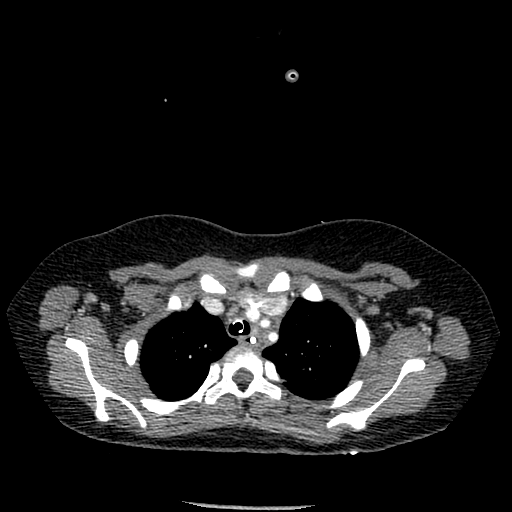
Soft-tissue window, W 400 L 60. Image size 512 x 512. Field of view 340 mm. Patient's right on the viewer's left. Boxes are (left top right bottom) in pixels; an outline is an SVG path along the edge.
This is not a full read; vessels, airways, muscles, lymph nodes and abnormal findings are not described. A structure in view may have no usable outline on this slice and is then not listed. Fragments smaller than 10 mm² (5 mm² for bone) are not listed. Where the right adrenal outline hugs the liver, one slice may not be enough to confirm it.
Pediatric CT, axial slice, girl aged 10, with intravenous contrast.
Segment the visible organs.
Right breast: outline M158 215L199 218L223 228L225 236L215 244L197 248L131 244L117 241L111 237L112 231L122 224Z
Right lung: outline M195 303L221 321L229 338V347L209 364L207 374L193 393L182 399H163L153 391L142 373V348L146 336L157 324L176 312L187 311Z
Spinal canal: (233 368 252 386)
Esophagus: (241 334 261 345)
Left lung: outline M299 298L334 304L348 316L355 330L357 361L344 387L329 397L311 399L294 393L286 385L287 380L279 373L276 364L263 354L280 338L282 320Z
Left breast: (323 219 405 238)
Skeleton: outline M68 338L80 340L85 344L88 352L91 373L94 379L101 386L125 399L133 405L144 419V427L140 424L136 416L124 403L119 399L110 396L106 397L103 401V406L107 413L108 419L103 421L98 418L95 412L96 399L93 394L94 391L85 374L81 358L73 350L65 345L66 340Z; (124 340 138 365); (142 399 180 414); (168 295 181 309); outline M250 353L257 357L262 364L266 362L273 364L277 378L270 379L264 370L262 371V377L280 389L281 394L278 399L272 398L260 391H254L247 396H238L226 392L218 397L214 403H206L205 392L200 401L191 399L208 376L211 366L217 364L221 369L237 356L249 355Z with a hole M239 367L247 368L254 376L243 394L237 389L231 378L232 374Z; (200 274 223 292); (240 265 255 275); (268 272 289 291); (303 284 321 300); outline M409 359L422 360L425 364L423 369L408 372L402 378L397 387L366 418L363 427L358 429L345 422H341L328 427V422L341 413H353L368 408L379 401L392 388L398 378L402 366Z; outline M356 381L361 382V385L353 398L341 406L333 407L338 395Z; (356 320 369 354)
Outer skin contour: outline M158 214L191 216L238 232L255 234L286 232L340 219H368L397 226L456 261L480 285L497 325L491 354L469 396L443 428L382 451L344 455L175 451L106 443L82 435L62 422L28 372L10 326V302L33 270L58 247Z